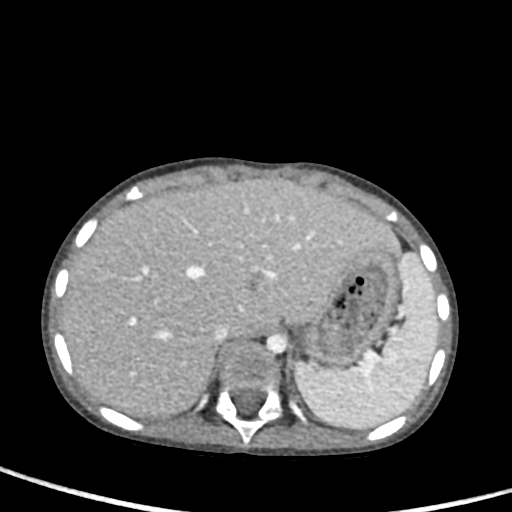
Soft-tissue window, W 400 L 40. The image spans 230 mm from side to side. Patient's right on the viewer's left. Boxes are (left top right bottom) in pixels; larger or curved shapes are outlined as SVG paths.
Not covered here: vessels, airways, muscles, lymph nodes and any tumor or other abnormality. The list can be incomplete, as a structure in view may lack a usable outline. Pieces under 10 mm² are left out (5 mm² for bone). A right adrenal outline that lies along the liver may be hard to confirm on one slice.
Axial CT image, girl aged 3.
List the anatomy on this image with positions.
- Liver: outline M263 178L292 180L351 202L392 230L399 240L401 252L395 256L384 249H371L347 260L325 299L306 322L272 323L221 343L214 352L204 389L187 409L177 415L159 419L136 417L98 399L74 369L64 323L70 275L94 231L119 209L150 196L201 185Z
- Spinal canal: (233 387 263 414)
- Spleen: outline M409 250L417 254L429 278L437 310V336L423 384L405 410L379 425L360 430L330 425L319 419L301 397L294 382L293 366L299 360L308 359L326 368L357 375L368 374L382 355L389 337L404 319L399 260Z
- Stomach: outline M374 251L391 255L396 266L398 299L389 323L372 346L354 362L334 367L316 361L304 350L297 330L316 317L343 269L355 258Z
- Bones: (55 336 71 370); (56 271 67 294); (76 222 95 245); (102 409 139 429); (129 188 139 198); (198 396 206 409); outline M271 391L275 393L277 396L280 412L276 417L265 421L253 432L248 439H245L238 429L227 420L218 410L220 397L222 394L225 393L227 394L232 403L235 409V415L239 420L245 422L256 421L259 419L260 411L266 402L269 392Z; (293 404 302 418); (370 418 403 439); (420 246 435 270); (430 351 443 381); (438 296 449 318)
- Skin surface: outline M202 157L332 166L382 188L401 202L425 228L451 278L457 303L458 336L444 392L432 413L415 431L392 445L353 456L303 460H273L247 455L205 456L120 440L85 419L64 398L48 366L41 327L44 287L62 242L100 197L127 178L155 166Z